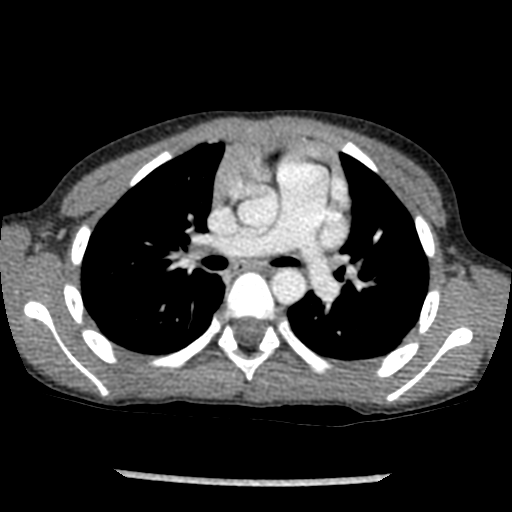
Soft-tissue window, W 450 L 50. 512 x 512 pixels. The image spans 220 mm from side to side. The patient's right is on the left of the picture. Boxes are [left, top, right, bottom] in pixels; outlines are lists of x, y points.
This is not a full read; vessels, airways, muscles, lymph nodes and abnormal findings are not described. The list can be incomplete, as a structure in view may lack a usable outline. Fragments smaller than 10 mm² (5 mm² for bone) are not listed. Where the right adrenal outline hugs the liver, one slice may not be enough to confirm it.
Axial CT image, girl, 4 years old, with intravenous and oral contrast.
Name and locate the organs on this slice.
Right lung: outline 218,143 223,145 223,152 213,176 205,228 198,229 194,216 188,213 185,247 170,249 163,258 168,262 165,269 170,272 180,269 190,275 200,269 217,275 223,284 221,301 205,330 175,351 148,353 125,347 101,330 84,304 82,264 90,237 99,221 118,201 155,169 200,144; [203, 256, 226, 269]
Heart: outline 282,150 309,154 341,172 348,195 347,237 336,247 319,252 274,251 243,256 214,252 210,248 207,231 212,203 260,159
Thymus: outline 279,137 303,137 323,142 333,147 336,155 333,158 324,159 293,147 273,149 213,196 218,167 227,148 241,142 268,140
Esophagus: [231, 262, 263, 274]
Spinal canal: [236, 320, 263, 345]
Left lung: outline 343,154 374,173 404,207 427,262 427,288 417,319 393,348 369,357 343,358 320,353 295,333 288,317 289,309 308,293 319,300 326,316 345,285 350,284 361,292 378,284 375,276 361,278 359,274 364,260 353,260 343,250 353,220 353,199 342,165 with a hole 379,226 384,233 379,242 373,244 371,236
Bones: outline 31,301 38,302 45,307 52,320 55,332 63,345 71,355 101,383 107,391 105,395 103,395 92,380 71,361 62,349 51,329 41,320 27,316 25,314 24,307 27,303; [64, 285, 82, 322]; [71, 227, 89, 263]; outline 87,330 94,331 107,340 110,345 111,352 115,360 114,361 107,362 103,360 86,343 83,337 83,333; outline 164,152 167,152 170,155 168,159 153,168 134,184 130,183 132,178 142,167; outline 214,318 219,322 219,329 210,337 207,343 200,350 176,366 159,365 156,363 156,361 160,358 167,357 179,352 201,337 209,329; outline 227,327 232,331 232,335 236,343 236,347 232,351 232,353 245,360 253,360 264,353 260,349 260,344 265,333 269,328 273,330 277,338 277,346 274,347 267,357 254,369 250,379 248,379 246,373 239,366 236,365 229,357 225,349 219,344 219,341 224,330; [227, 273, 273, 318]; outline 284,321 287,323 289,331 307,349 325,363 321,371 318,371 307,362 290,345 279,329 280,324; outline 349,142 353,144 373,162 376,168 374,170 359,159 343,151 343,147; outline 410,343 417,344 416,351 411,358 390,375 380,376 378,372 382,367 385,359 393,351; outline 461,327 467,328 472,333 471,339 466,344 455,346 445,351 414,384 396,398 391,400 387,398 389,394 395,392 413,379 432,360 448,336 454,330; [416, 217, 434, 255]; [420, 291, 439, 332]
Skin surface: outline 274,109 321,110 374,122 413,141 443,169 453,188 469,238 485,253 510,267 507,300 510,305 490,357 473,386 453,399 417,413 382,416 332,406 253,408 171,403 104,408 56,391 39,381 26,366 1,305 4,301 0,278 1,220 40,202 78,162 122,136 193,113